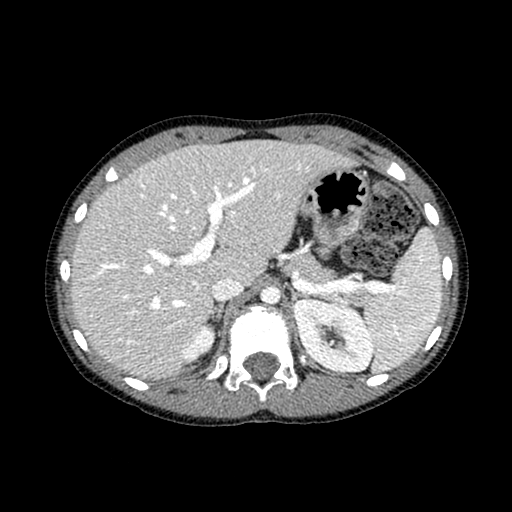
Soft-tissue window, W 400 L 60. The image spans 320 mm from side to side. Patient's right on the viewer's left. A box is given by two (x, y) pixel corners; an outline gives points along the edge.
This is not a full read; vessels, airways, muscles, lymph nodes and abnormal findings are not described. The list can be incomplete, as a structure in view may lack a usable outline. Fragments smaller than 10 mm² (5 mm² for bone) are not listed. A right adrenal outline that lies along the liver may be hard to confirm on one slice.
Axial CT, 11 y, male, with intravenous and oral contrast.
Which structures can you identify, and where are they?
Spinal canal at outline (254, 354) (268, 355) (276, 359) (277, 367) (268, 379) (258, 378) (251, 373) (245, 366) (245, 360). The liver is at outline (246, 140) (312, 144) (342, 154) (358, 164) (329, 167) (311, 180) (299, 203) (286, 243) (267, 260) (263, 270) (247, 287) (232, 277) (222, 277) (209, 286) (210, 313) (197, 336) (183, 350) (174, 376) (150, 379) (122, 371) (95, 351) (74, 310) (71, 292) (74, 251) (90, 208) (124, 177) (160, 156) (187, 146). The spleen is at outline (424, 226) (431, 229) (439, 254) (437, 317) (424, 340) (409, 357) (391, 369) (374, 373) (371, 367) (375, 344) (365, 318) (366, 307) (376, 296) (392, 288) (398, 264). The stomach is at outline (344, 167) (355, 167) (366, 175) (369, 197) (357, 231) (342, 241) (328, 259) (321, 260) (316, 256) (312, 220) (303, 212) (304, 196) (310, 184) (321, 173). Pancreas at outline (303, 253) (311, 254) (320, 265) (323, 265) (330, 270) (335, 271) (337, 277) (323, 282) (308, 281) (303, 279) (301, 274) (295, 269) (290, 273) (288, 277) (283, 272) (282, 266) (287, 264) (292, 257); outline (359, 289) (366, 290) (373, 296) (362, 307) (356, 306) (352, 303) (345, 304) (330, 301) (318, 295) (344, 294). Large intestine at outline (380, 180) (398, 187) (421, 215) (411, 238) (401, 248) (390, 273) (386, 276) (373, 274) (367, 269) (348, 267) (341, 257) (342, 245) (355, 236) (362, 226) (370, 202) (371, 187). Right kidney at outline (208, 324) (213, 328) (214, 331) (214, 340) (211, 347) (195, 360) (189, 363) (185, 363) (184, 354) (188, 346) (198, 338). Left kidney: outline (303, 299) (339, 304) (355, 310) (360, 315) (373, 345) (373, 352) (365, 369) (358, 372) (333, 370) (317, 361) (308, 352) (300, 338) (294, 313) (296, 303). Skeleton: (60, 260)-(70, 280); (73, 330)-(87, 350); (75, 203)-(86, 222); (106, 167)-(117, 181); (124, 377)-(148, 390); (207, 356)-(227, 379); outline (253, 306) (262, 306) (281, 315) (287, 328) (287, 343) (292, 358) (293, 372) (297, 379) (295, 386) (291, 389) (283, 380) (281, 383) (274, 383) (266, 391) (263, 400) (249, 384) (263, 389) (268, 384) (277, 381) (274, 374) (280, 367) (280, 362) (278, 357) (271, 352) (256, 351) (246, 356) (242, 366) (250, 378) (241, 381) (234, 390) (229, 389) (225, 384) (230, 373) (232, 344) (230, 330) (236, 319) (250, 312); (366, 374)-(388, 386); (387, 162)-(405, 180); (424, 203)-(438, 224); (425, 326)-(441, 349); (441, 257)-(452, 280). The outer skin contour is at outline (310, 112) (346, 116) (377, 130) (405, 151) (448, 201) (465, 243) (469, 283) (461, 324) (440, 363) (421, 382) (389, 401) (357, 415) (325, 423) (244, 423) (222, 427) (184, 425) (150, 415) (88, 381) (75, 368) (60, 344) (50, 322) (44, 294) (46, 256) (52, 233) (66, 200) (79, 182) (122, 140) (167, 118) (202, 114) (263, 120).